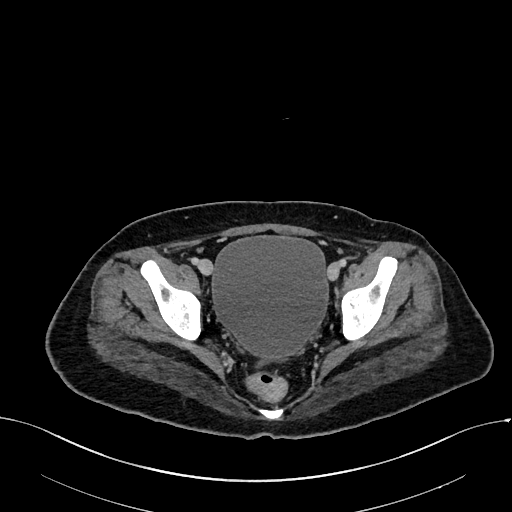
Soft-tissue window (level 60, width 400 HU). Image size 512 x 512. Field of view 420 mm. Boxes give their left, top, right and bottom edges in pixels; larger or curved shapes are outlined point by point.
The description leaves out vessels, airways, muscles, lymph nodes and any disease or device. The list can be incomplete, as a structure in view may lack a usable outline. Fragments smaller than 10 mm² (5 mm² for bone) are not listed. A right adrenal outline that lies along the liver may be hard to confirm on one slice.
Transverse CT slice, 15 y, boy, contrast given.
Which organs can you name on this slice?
Urinary bladder and rectum.
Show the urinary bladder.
Outline (254, 235) (302, 238) (318, 246) (324, 255) (328, 295) (323, 319) (299, 352) (280, 359) (262, 358) (251, 353) (224, 327) (214, 311) (211, 284) (218, 254) (235, 240).
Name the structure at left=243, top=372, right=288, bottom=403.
Rectum.
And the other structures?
- Skeleton: outline (148, 260) (152, 260) (157, 265) (171, 286) (190, 292) (199, 302) (200, 329) (196, 338) (186, 339) (182, 337) (162, 317) (151, 288) (141, 273) (142, 265); left=262, top=410, right=281, bottom=417; outline (387, 256) (397, 261) (397, 267) (385, 296) (381, 313) (369, 331) (357, 339) (348, 339) (342, 330) (342, 299) (351, 290) (369, 284) (376, 275) (380, 261)
- Outer skin contour: outline (228, 200) (324, 202) (417, 232) (453, 269) (483, 319) (493, 343) (489, 369) (470, 383) (394, 415) (306, 439) (243, 439) (202, 433) (127, 413) (73, 391) (60, 378) (48, 358) (46, 332) (62, 299) (92, 255) (136, 220) (174, 208)